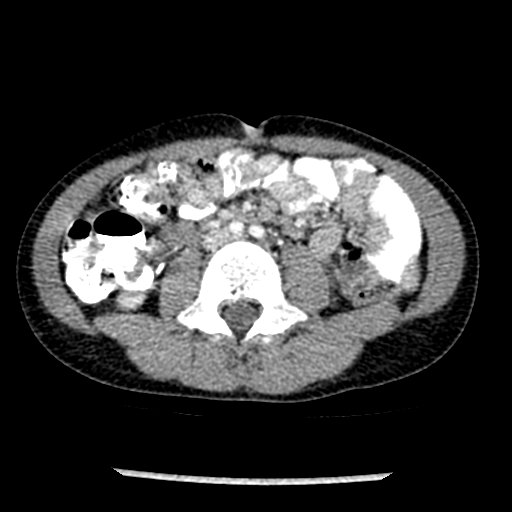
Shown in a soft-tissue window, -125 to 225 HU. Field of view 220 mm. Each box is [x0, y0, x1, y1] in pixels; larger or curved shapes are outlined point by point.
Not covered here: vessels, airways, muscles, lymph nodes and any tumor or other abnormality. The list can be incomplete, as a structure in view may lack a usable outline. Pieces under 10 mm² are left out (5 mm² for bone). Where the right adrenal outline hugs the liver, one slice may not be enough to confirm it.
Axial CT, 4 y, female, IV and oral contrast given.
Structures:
Large intestine: outline 167,156 207,156 214,160 217,171 185,183 150,238 149,255 154,261 164,263 164,268 145,291 125,289 98,303 83,301 71,290 66,277 61,254 65,233 78,215 108,204 116,189 137,168; outline 344,240 351,240 359,245 366,263 385,280 396,286 398,289 397,297 392,300 376,301 360,306 354,306 345,299 333,266 336,248; about 25.8 cm² on this slice. Right kidney: [116, 290, 144, 309]. The small intestine is at outline 234,146 248,147 255,158 266,153 276,153 287,160 299,156 326,159 356,157 372,162 376,174 391,173 407,192 420,219 420,277 417,286 405,290 378,272 356,239 339,241 329,261 314,255 310,248 312,224 303,217 284,215 271,198 256,188 245,189 229,197 171,257 158,259 153,254 151,242 185,186 216,175 221,169 217,154; about 33.1 cm² on this slice. Skeleton: outline 233,242 254,244 270,255 277,266 283,298 290,306 301,311 305,319 295,321 281,332 257,333 249,337 248,332 261,315 263,306 254,297 243,294 235,300 223,299 217,305 216,311 228,327 229,335 190,328 178,319 199,296 204,273 217,252. Outer skin contour at outline 208,112 248,121 301,114 344,124 410,154 452,188 465,206 475,229 479,275 467,323 454,344 438,360 410,376 374,387 306,402 262,403 159,396 117,389 74,371 41,344 25,318 16,283 19,243 40,200 68,171 106,146 154,124.